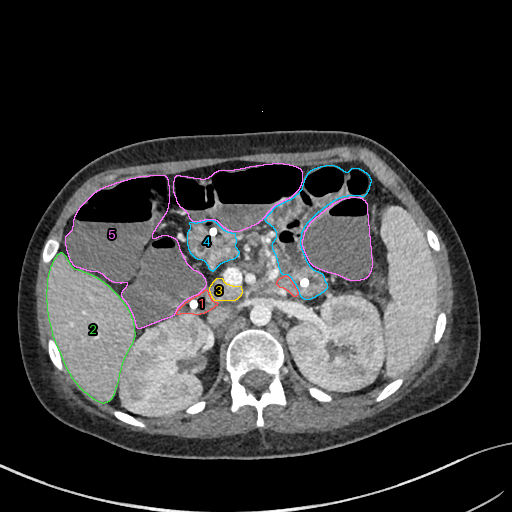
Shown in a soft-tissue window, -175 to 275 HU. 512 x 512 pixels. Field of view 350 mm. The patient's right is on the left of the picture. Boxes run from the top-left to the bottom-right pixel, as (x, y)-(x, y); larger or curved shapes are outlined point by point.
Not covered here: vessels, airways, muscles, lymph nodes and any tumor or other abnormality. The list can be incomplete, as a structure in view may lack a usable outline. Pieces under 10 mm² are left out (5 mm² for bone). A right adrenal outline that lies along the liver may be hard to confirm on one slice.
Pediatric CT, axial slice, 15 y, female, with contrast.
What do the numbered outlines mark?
1: duodenum
2: liver
3: pancreas
4: small bowel
5: large bowel
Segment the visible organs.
[{"structure": "liver", "location": ["outline (60, 252) (75, 269) (107, 284) (126, 305) (133, 319) (133, 342) (123, 360) (114, 394) (104, 403) (93, 399) (73, 380) (52, 335) (46, 301) (47, 278) (50, 266)"]},
{"structure": "large bowel", "location": ["outline (149, 175) (165, 175) (169, 185) (168, 208) (152, 237) (168, 235) (175, 238) (186, 262) (203, 275) (206, 285) (198, 294) (185, 300) (174, 315) (137, 328) (121, 296) (127, 283) (113, 282) (97, 271) (74, 266) (66, 250) (65, 236) (72, 229) (77, 210) (94, 192) (116, 182)", "outline (272, 163) (300, 168) (301, 185) (291, 197) (276, 204) (262, 220) (245, 229) (231, 231) (214, 219) (192, 221) (176, 201) (173, 192) (176, 175) (204, 179) (218, 170)", "outline (349, 197) (360, 197) (367, 203) (372, 267) (369, 275) (360, 280) (349, 280) (313, 266) (302, 246) (304, 231) (309, 223) (333, 203)"]},
{"structure": "right kidney", "location": ["outline (181, 315) (197, 316) (207, 328) (199, 351) (175, 362) (178, 371) (189, 372) (200, 380) (202, 390) (199, 398) (182, 411) (167, 416) (148, 416) (125, 409) (120, 400) (119, 384) (130, 350) (142, 334)"]},
{"structure": "duodenum", "location": ["outline (206, 289) (211, 299) (218, 303) (217, 305) (210, 310) (200, 314) (176, 314) (177, 310) (185, 302)", "outline (285, 275) (290, 278) (297, 289) (298, 294) (296, 296) (293, 296) (287, 290) (282, 287) (279, 287) (276, 284) (277, 280)"]},
{"structure": "small bowel", "location": ["outline (206, 220) (213, 220) (224, 230) (235, 233) (235, 246) (239, 251) (235, 258) (221, 263) (213, 271) (208, 268) (203, 260) (195, 258) (190, 253) (187, 245) (187, 232) (190, 228) (189, 222) (196, 223)", "outline (325, 165) (334, 165) (346, 172) (351, 168) (359, 168) (369, 175) (371, 182) (364, 196) (348, 195) (334, 200) (304, 227) (300, 244) (305, 258) (314, 270) (323, 274) (327, 283) (323, 292) (304, 299) (292, 279) (280, 272) (271, 245) (276, 232) (264, 219) (275, 206) (299, 192) (310, 170)"]},
{"structure": "pancreas", "location": ["outline (216, 278) (222, 278) (227, 284) (233, 286) (241, 286) (241, 295) (235, 300) (214, 300) (210, 294) (209, 287)"]},
{"structure": "vertebral canal", "location": ["outline (254, 370) (264, 371) (272, 376) (272, 380) (270, 383) (261, 390) (250, 390) (242, 383) (245, 374)"]},
{"structure": "left kidney", "location": ["outline (340, 295) (360, 296) (376, 308) (384, 348) (383, 363) (375, 379) (365, 387) (350, 391) (325, 389) (306, 378) (298, 369) (286, 340) (291, 328) (310, 322) (321, 333) (328, 353) (350, 354) (354, 348) (334, 339) (320, 313) (325, 300)"]},
{"structure": "spleen", "location": ["outline (393, 205) (403, 208) (418, 226) (431, 252) (438, 280) (437, 310) (429, 337) (413, 364) (397, 377) (386, 373) (383, 334) (383, 319) (391, 294) (388, 250) (381, 234) (381, 220) (384, 210)"]},
{"structure": "bone", "location": ["outline (49, 240) (54, 240) (57, 242) (57, 249) (54, 255) (48, 261) (44, 261) (43, 253) (46, 244)", "outline (51, 340) (55, 344) (60, 356) (60, 369) (54, 364) (49, 354) (48, 345)", "(114, 412)-(143, 426)", "(187, 401)-(204, 414)", "outline (246, 330) (268, 333) (277, 341) (283, 351) (283, 361) (278, 369) (278, 377) (285, 403) (270, 403) (263, 407) (261, 416) (263, 425) (260, 426) (257, 424) (258, 411) (255, 406) (245, 404) (235, 411) (231, 409) (233, 404) (232, 379) (227, 369) (226, 355) (231, 341) (239, 333) with a hole (256, 367) (275, 375) (269, 386) (270, 391) (263, 394) (259, 401) (251, 394) (247, 395) (245, 389) (237, 381) (248, 369)", "(310, 388)-(330, 401)", "outline (398, 379) (402, 381) (399, 387) (394, 392) (378, 401) (377, 398) (385, 387)", "(427, 230)-(439, 250)", "outline (441, 313) (445, 315) (445, 327) (440, 338) (437, 341) (435, 341) (434, 336) (436, 322) (438, 316)"]},
{"structure": "body surface (skin)", "location": ["outline (282, 130) (333, 130) (369, 138) (397, 157) (442, 207) (467, 256) (479, 307) (479, 353) (471, 379) (464, 389) (444, 405) (364, 439) (316, 453) (265, 459) (184, 459) (138, 453) (80, 431) (55, 417) (37, 397) (24, 367) (18, 335) (18, 288) (32, 235) (57, 194) (90, 162) (137, 142) (172, 136)"]}]